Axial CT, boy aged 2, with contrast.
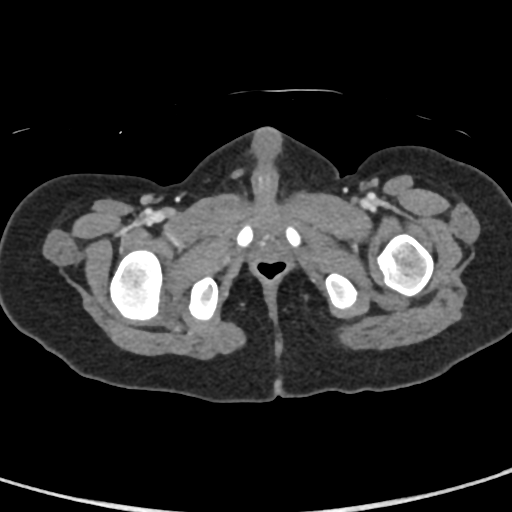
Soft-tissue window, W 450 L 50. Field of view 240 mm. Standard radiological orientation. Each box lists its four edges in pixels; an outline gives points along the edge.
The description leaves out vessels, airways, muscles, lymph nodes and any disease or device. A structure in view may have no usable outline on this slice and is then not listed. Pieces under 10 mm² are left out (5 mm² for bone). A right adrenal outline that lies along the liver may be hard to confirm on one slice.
Structures:
Rectum: left=253, top=258, right=289, bottom=282
Right proximal femur: outline (135, 251) (151, 252) (157, 258) (162, 274) (157, 312) (152, 317) (143, 320) (132, 319) (123, 315) (115, 306) (110, 294) (111, 281) (120, 262)
Left proximal femur: outline (399, 234) (408, 234) (414, 238) (430, 253) (433, 259) (433, 271) (428, 282) (413, 296) (404, 295) (389, 288) (384, 283) (383, 275) (378, 267) (377, 260) (382, 251) (389, 241)
Other bones: left=190, top=278, right=217, bottom=319; left=238, top=227, right=251, bottom=245; left=286, top=228, right=299, bottom=245; left=326, top=274, right=356, bottom=308
Skin surface: outline (260, 128) (277, 130) (312, 148) (332, 162) (342, 175) (386, 148) (421, 146) (480, 170) (509, 192) (510, 337) (471, 355) (432, 379) (407, 387) (359, 393) (328, 392) (255, 403) (218, 403) (164, 391) (119, 387) (87, 377) (1, 315) (1, 224) (35, 188) (68, 174) (125, 174) (159, 183) (174, 182) (221, 146)